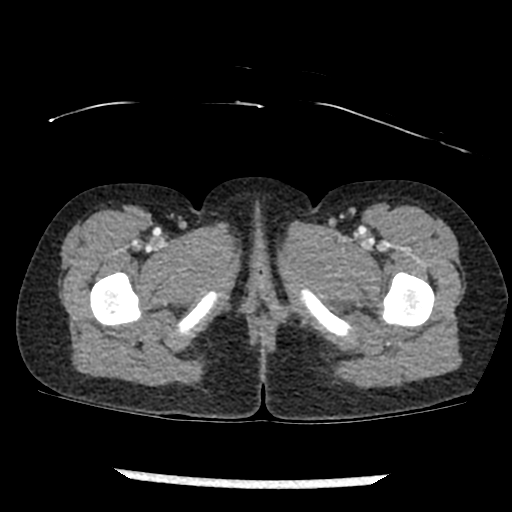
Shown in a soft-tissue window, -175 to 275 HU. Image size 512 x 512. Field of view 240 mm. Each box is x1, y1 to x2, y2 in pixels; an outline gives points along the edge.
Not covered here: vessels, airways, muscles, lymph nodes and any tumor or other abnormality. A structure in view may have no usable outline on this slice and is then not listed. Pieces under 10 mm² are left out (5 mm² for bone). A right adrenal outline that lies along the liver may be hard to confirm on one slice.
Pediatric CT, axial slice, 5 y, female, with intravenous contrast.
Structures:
The right proximal femur is at x1=91 y1=273 x2=139 y2=324. The left proximal femur is at x1=384 y1=273 x2=433 y2=325. Other bones: outline [209, 292, 214, 292, 216, 294, 216, 298, 211, 307, 198, 322, 191, 327, 186, 333, 181, 332, 179, 330, 179, 323]; outline [302, 290, 308, 290, 332, 314, 347, 323, 349, 326, 347, 333, 345, 335, 338, 335, 330, 331, 320, 323, 316, 317, 311, 313, 301, 298]. Outer skin contour at outline [243, 177, 279, 180, 313, 196, 355, 182, 407, 180, 430, 186, 454, 201, 483, 236, 508, 289, 508, 302, 497, 337, 475, 384, 455, 399, 416, 413, 364, 421, 301, 424, 262, 413, 233, 422, 127, 413, 67, 399, 36, 378, 18, 344, 18, 298, 38, 242, 53, 218, 69, 201, 92, 188, 118, 183, 158, 185, 199, 198, 224, 182].